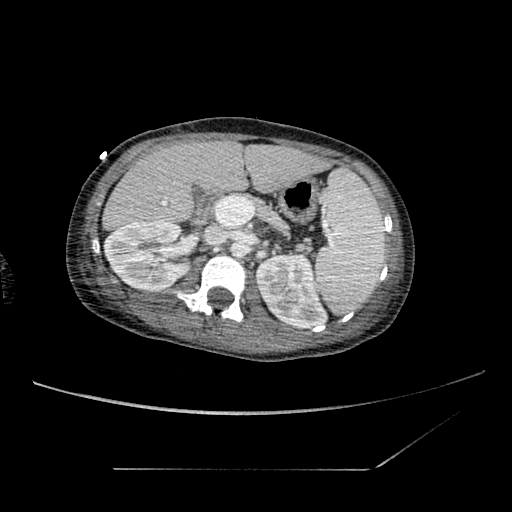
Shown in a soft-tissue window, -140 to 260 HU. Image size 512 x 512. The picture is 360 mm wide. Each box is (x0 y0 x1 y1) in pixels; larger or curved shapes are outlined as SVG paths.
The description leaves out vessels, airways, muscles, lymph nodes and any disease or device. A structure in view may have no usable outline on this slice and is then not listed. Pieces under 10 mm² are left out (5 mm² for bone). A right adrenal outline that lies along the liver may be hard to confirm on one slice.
Pediatric CT, axial slice, female, 15 years old, IV contrast given.
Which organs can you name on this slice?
Spinal canal, liver, spleen, stomach, pancreas, duodenum, right kidney and left kidney.
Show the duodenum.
Outline M200 191L215 193L217 194V197L211 202L204 225L196 227L192 224V218L196 208L197 194Z.
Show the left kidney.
Outline M284 254L301 255L309 261L317 296L327 316L323 323L310 327L286 323L275 316L263 300L256 281L258 267L264 261Z.
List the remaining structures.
- Spinal canal: (209 289 231 305)
- Liver: outline M222 140L243 145L285 146L332 166L269 192L258 191L250 177L247 188L243 190H211L195 183L191 187L192 212L184 220L139 218L112 230L102 227L104 208L114 188L141 159L169 146Z
- Spleen: outline M336 168L352 170L367 184L381 212L384 229V256L375 285L360 305L341 315L334 314L327 306L315 278L316 257L327 244L329 235L320 193L328 175Z
- Stomach: (278 177 317 223)
- Pancreas: outline M231 192L251 194L262 200L285 221L289 227L290 234L282 235L276 231L257 213L250 199L239 194L229 195L228 194Z; (296 243 316 256)
- Right kidney: outline M142 220L171 222L180 228V236L167 258L173 263L186 259L189 261V269L164 289L143 291L131 287L113 270L104 253L103 243L110 234L126 224Z
- Bones: (93 240 98 251); outline M220 256L233 259L241 266L244 272L243 289L239 294L238 300L239 310L242 315L240 321L222 316V312L226 310L235 299V296L222 285L212 286L207 291L206 303L211 308L209 314L198 309L193 311L186 302L178 296V293H196L202 284V272L205 266L210 260Z; (313 325 324 331); (342 312 353 321); (379 267 387 280); (384 216 391 231)
- Skin surface: (1 258 12 294); outline M220 116L255 118L311 130L361 150L384 170L407 211L415 251L409 290L399 312L385 330L354 347L330 355L287 361H254L138 335L100 317L82 303L68 275L66 240L74 205L91 172L109 150L133 136L164 126Z